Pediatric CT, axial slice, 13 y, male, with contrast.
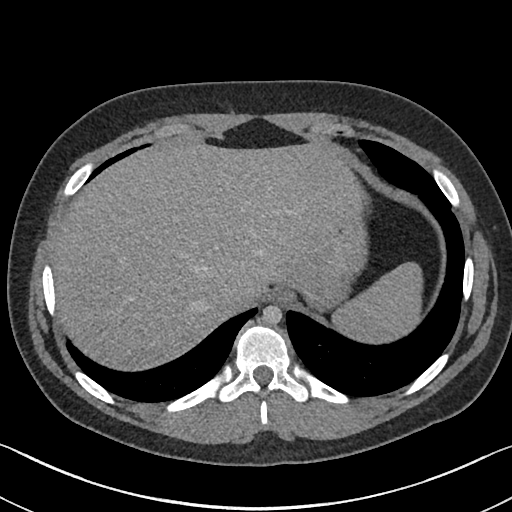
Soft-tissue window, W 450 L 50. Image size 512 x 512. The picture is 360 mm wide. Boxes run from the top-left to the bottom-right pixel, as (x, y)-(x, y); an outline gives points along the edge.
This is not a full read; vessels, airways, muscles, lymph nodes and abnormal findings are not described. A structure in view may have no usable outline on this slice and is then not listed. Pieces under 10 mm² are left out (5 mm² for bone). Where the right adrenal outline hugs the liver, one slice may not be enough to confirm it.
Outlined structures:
Spinal canal: (253, 366)-(273, 385). The right lung is at outline (249, 310) (254, 310) (254, 313) (236, 333) (225, 360) (214, 375) (192, 391) (164, 401) (138, 401) (110, 391) (84, 371) (68, 347) (70, 344) (86, 358) (109, 370) (145, 372) (183, 356) (225, 322); about 26.1 cm² on this slice. Left lung at outline (363, 140) (391, 148) (412, 160) (431, 177) (447, 199) (463, 241) (459, 316) (451, 338) (416, 377) (396, 389) (376, 395) (351, 395) (319, 379) (296, 352) (286, 323) (286, 315) (296, 312) (357, 344) (386, 346) (407, 338) (438, 301) (448, 267) (444, 230) (417, 193) (399, 187) (378, 170) (361, 145); about 60.9 cm² on this slice. The esophagus is at (272, 287)-(296, 309); about 2.1 cm² on this slice. The liver is at outline (192, 143) (226, 149) (281, 148) (304, 144) (324, 146) (359, 179) (369, 195) (371, 209) (365, 217) (357, 214) (330, 217) (320, 225) (310, 274) (314, 309) (298, 289) (270, 281) (244, 307) (220, 321) (173, 359) (138, 370) (108, 366) (81, 350) (62, 325) (56, 298) (55, 266) (63, 220) (82, 189) (128, 156) (157, 146); about 240.1 cm² on this slice. Spleen at outline (407, 262) (420, 264) (423, 278) (421, 312) (408, 332) (390, 341) (368, 343) (343, 334) (333, 325) (331, 318) (338, 308) (391, 270); about 24.4 cm² on this slice. The stomach is at outline (344, 216) (358, 216) (367, 220) (370, 240) (369, 259) (362, 274) (353, 282) (350, 296) (332, 310) (321, 314) (317, 310) (312, 279) (318, 233) (327, 220); about 21.1 cm² on this slice. Skeleton at (42, 267)-(54, 313); outline (86, 165) (90, 165) (89, 174) (86, 179) (73, 193) (66, 194) (65, 189) (72, 176); outline (78, 372) (84, 374) (104, 389) (110, 396) (112, 403) (104, 401) (87, 391) (76, 377) (76, 373); outline (216, 378) (219, 378) (220, 380) (212, 397) (207, 397) (195, 405) (182, 410) (168, 410) (168, 406) (176, 400) (197, 390); outline (255, 326) (268, 328) (283, 340) (289, 360) (286, 373) (307, 391) (307, 397) (304, 400) (298, 401) (280, 388) (270, 389) (268, 385) (274, 373) (265, 364) (258, 365) (252, 371) (252, 377) (259, 386) (257, 391) (244, 391) (229, 401) (223, 401) (220, 398) (221, 390) (234, 381) (241, 372) (236, 363) (238, 342) (248, 329); (225, 367)-(231, 381); (260, 402)-(267, 423); outline (296, 367) (307, 375) (315, 378) (342, 394) (347, 400) (343, 403) (336, 403) (312, 395) (311, 386) (307, 378) (304, 375) (296, 376) (294, 373) (294, 369); outline (444, 355) (447, 356) (447, 359) (437, 374) (420, 388) (410, 393) (407, 393) (415, 381) (440, 357); outline (435, 171) (445, 176) (454, 187) (458, 198) (458, 202) (455, 205) (450, 201) (437, 183) (434, 176); (463, 259)-(473, 298). Outer skin contour at outline (242, 80) (331, 80) (392, 92) (442, 120) (467, 145) (484, 169) (511, 225) (511, 336) (484, 389) (457, 414) (396, 441) (339, 459) (268, 467) (227, 467) (161, 457) (91, 431) (61, 413) (34, 380) (12, 332) (6, 280) (16, 216) (32, 175) (47, 150) (84, 114) (122, 94) (172, 84).